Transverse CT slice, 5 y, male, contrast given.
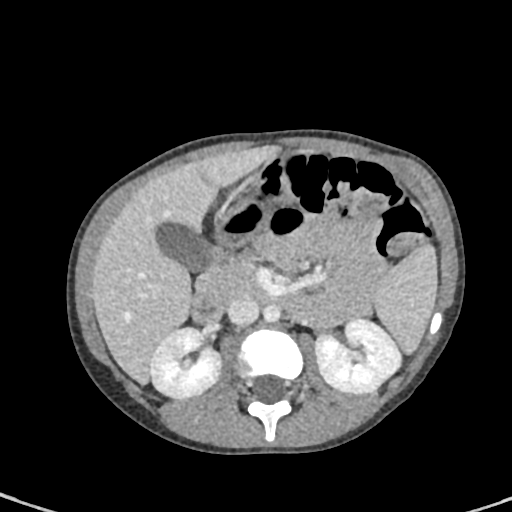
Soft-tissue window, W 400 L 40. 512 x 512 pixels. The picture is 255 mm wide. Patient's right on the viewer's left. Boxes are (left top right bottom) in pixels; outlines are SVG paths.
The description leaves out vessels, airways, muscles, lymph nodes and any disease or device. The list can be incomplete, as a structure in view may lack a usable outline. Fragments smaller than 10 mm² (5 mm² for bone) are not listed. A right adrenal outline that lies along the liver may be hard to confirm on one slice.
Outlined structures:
Spinal canal at (253 376 285 403). Liver at outline M267 146H278L279 149L247 175L219 189L202 218L200 232L169 219L156 226L153 234L155 249L187 275L189 311L180 323L157 341L149 356L148 380L141 383L113 355L96 312L94 273L102 239L132 195L154 178L205 158Z. Gallbladder: (156 222 210 272). Spleen: outline M427 242L433 246L436 261L434 302L419 344L412 353L405 354L376 313L374 297L383 276Z. The stomach is at outline M276 152L281 154L283 160L284 191L270 209L264 227L241 249L233 250L221 246L213 236L215 227L231 203L257 179L263 165Z. The pancreas is at (195 260 269 301). Duodenum at (191 293 229 324); (211 246 224 263); (276 295 310 316). Small intestine: outline M285 203L300 207L309 216L347 222L379 220L372 248L388 266L375 286L370 314L350 317L325 328L300 321L311 310L312 302L307 293L299 290L326 282L333 275L335 264L326 258L303 257L297 262L296 272L288 273L252 248L266 228L272 211Z. Large intestine: outline M286 152L349 156L381 164L422 209L434 236L400 259L382 256L375 248L381 229L378 217L344 219L312 214L298 203L285 199Z. Right kidney at outline M187 327L201 333L219 354L221 374L218 380L201 394L175 398L161 392L153 385L150 361L154 351L167 335Z. Left kidney at outline M353 319H366L380 327L393 340L400 355V367L371 393L343 392L332 387L323 378L316 361V337L321 333H328L347 348L349 345L345 325Z. Bones: (240 330 302 379); outline M282 400L287 401L291 409L288 413L280 416L277 419L275 423L274 437L271 441H268L265 437L266 431L264 423L259 417L252 415L248 411V407L252 402L255 401L266 405H272Z; (430 313 441 333). Skin surface at outline M295 129L340 131L388 144L417 156L437 174L455 208L463 243L465 280L457 320L439 357L410 396L373 427L345 443L311 452L257 454L209 453L178 445L149 431L122 412L101 392L82 365L72 341L66 306L68 262L75 236L87 212L105 190L138 166L171 148L219 134Z.